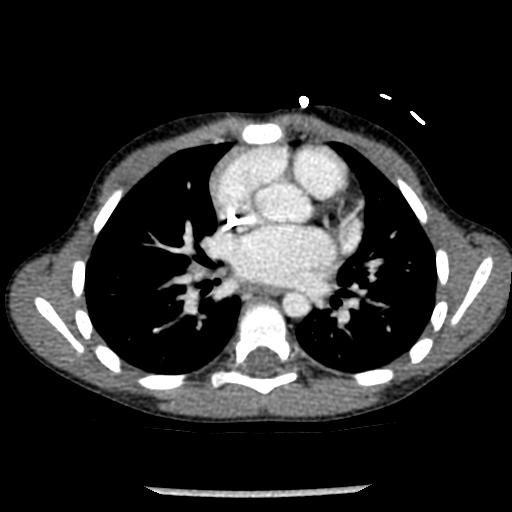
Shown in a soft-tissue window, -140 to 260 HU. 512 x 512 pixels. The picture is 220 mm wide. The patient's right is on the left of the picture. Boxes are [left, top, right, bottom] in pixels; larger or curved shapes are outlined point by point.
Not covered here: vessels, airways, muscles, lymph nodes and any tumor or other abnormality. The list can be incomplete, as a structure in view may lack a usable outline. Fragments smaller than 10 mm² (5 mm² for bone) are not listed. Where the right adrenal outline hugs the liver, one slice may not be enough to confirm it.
Pediatric CT, axial slice, boy, 5 years old, IV and oral contrast given.
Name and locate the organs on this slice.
| Label | Position |
|---|---|
| Vertebral canal | [247, 349, 276, 376] |
| Right lung | outline 222,142 230,147 210,181 218,224 204,241 203,248 222,262 223,288 241,300 235,331 221,353 199,369 182,374 141,371 121,359 92,325 84,299 90,248 124,194 153,166 177,150 |
| Left lung | outline 345,146 364,157 399,191 431,245 436,273 431,313 414,342 389,361 358,370 334,367 316,359 302,347 296,335 298,325 315,312 326,315 338,328 342,328 366,298 366,291 358,282 344,284 339,279 358,249 365,229 366,200 355,173 340,151 |
| Heart | outline 321,144 336,153 362,197 360,236 335,271 332,293 319,297 296,289 239,279 234,270 224,261 215,259 211,251 212,236 222,215 218,191 228,166 239,156 258,148 |
| Thymus | outline 236,145 246,145 250,147 241,151 231,158 221,172 214,190 214,196 219,210 218,214 212,200 210,190 210,177 212,172 221,160 |
| Esophagus | [255, 285, 283, 296] |
| Bone | outline 36,298 42,298 52,307 68,331 83,347 83,350 81,352 79,352 68,339 40,313 35,303; [72, 261, 84, 296]; [75, 310, 91, 338]; [94, 191, 121, 232]; [96, 346, 119, 372]; [139, 375, 183, 389]; outline 230,372 236,372 250,378 257,379 272,379 288,373 294,373 296,377 285,384 281,384 272,388 266,393 262,393 252,387 243,384 233,382 224,381 215,386 213,384 212,377 215,374; [236, 306, 289, 362]; [242, 124, 281, 144]; [355, 369, 392, 385]; [398, 180, 426, 222]; [410, 338, 432, 363]; [431, 302, 447, 330]; [436, 250, 448, 283]; outline 487,258 491,259 491,269 485,283 464,310 460,318 453,324 451,321 452,318 464,301 478,268 |
| Body surface (skin) | outline 309,103 345,110 392,133 415,154 443,197 458,212 510,240 510,304 493,331 473,350 407,397 364,415 312,424 210,425 163,419 121,405 59,375 24,347 4,308 4,288 23,261 71,223 100,169 118,149 142,132 183,116 205,112 261,112 295,104 305,108 |